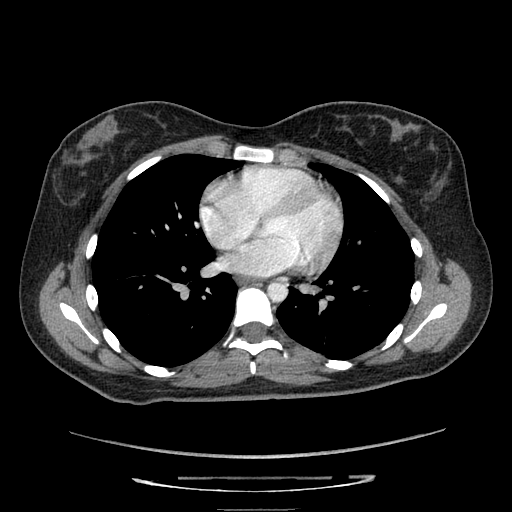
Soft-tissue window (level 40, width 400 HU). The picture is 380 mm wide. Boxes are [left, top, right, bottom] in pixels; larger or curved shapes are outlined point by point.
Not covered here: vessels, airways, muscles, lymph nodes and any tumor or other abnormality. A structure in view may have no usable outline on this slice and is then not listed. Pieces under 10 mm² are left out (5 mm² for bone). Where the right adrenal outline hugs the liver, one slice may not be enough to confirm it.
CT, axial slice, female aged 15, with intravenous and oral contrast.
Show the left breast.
Outline 342,102 371,103 406,111 434,124 453,139 463,160 477,233 474,239 457,247 435,244 406,210 399,196 378,175 337,155 288,142 284,125 289,117 317,105.
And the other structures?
- Right breast: outline 140,102 177,104 216,120 228,129 168,142 140,155 115,177 75,237 61,237 37,227 34,216 40,190 48,167 66,136 102,112
- Right lung: outline 180,154 200,154 239,163 213,178 203,188 197,204 197,218 193,221 193,226 203,233 213,251 213,258 199,269 199,276 213,278 222,273 228,274 237,290 231,320 225,332 208,349 178,365 155,365 132,354 103,319 92,276 92,259 102,226 124,187 155,164 with a hole 174,201 178,204 182,215 180,220 177,218 177,212 173,206 with a hole 154,273 173,281 188,282 188,299 182,301 179,294 156,278 with a hole 206,286 212,292 211,296 203,291
- Heart: outline 249,163 305,168 322,176 337,191 342,208 341,235 329,261 312,281 284,283 233,274 223,266 208,241 199,220 204,189 224,173
- Spinal canal: [243, 322, 265, 342]
- Esophagus: [255, 280, 267, 291]
- Left lung: outline 315,164 326,164 362,180 387,205 407,236 413,253 413,282 403,316 376,345 347,359 332,359 303,345 284,330 276,315 292,288 312,296 322,292 316,281 332,261 344,232 344,207 340,193 314,168 with a hole 324,293 336,298 318,315 317,300
- Skeleton: outline 61,303 64,303 75,310 82,325 97,340 97,343 95,343 76,322 68,319 63,314 60,308; [86, 235, 96, 257]; [86, 285, 97, 309]; outline 106,329 109,330 117,339 119,351 116,351 106,341 103,334 103,331; outline 158,156 159,159 154,163 152,163 135,176 131,178 128,177 128,175 140,164 151,158; [145, 366, 173, 376]; outline 237,339 245,341 249,344 260,343 264,340 275,340 281,345 281,348 279,349 275,347 267,347 255,354 252,354 245,349 229,346 232,342; [234, 146, 273, 162]; [234, 288, 272, 325]; [250, 362, 255, 373]; [326, 360, 350, 369]; outline 360,174 377,184 383,190 389,200 386,201 382,198 360,176; outline 398,325 401,325 402,327 400,335 391,345 383,349 382,348 386,344 387,337; outline 441,303 446,305 446,309 443,315 428,321 409,341 404,341 418,328 433,308; [410, 282, 421, 303]; [411, 239, 422, 256]
- Outer skin contour: outline 153,100 178,104 216,120 241,126 265,126 311,106 329,102 371,102 416,114 441,128 454,141 463,159 473,219 485,242 491,264 489,311 472,343 449,365 431,375 356,393 291,399 157,401 142,405 119,403 103,397 52,364 30,339 22,321 19,298 22,259 48,163 62,140 80,124 118,106